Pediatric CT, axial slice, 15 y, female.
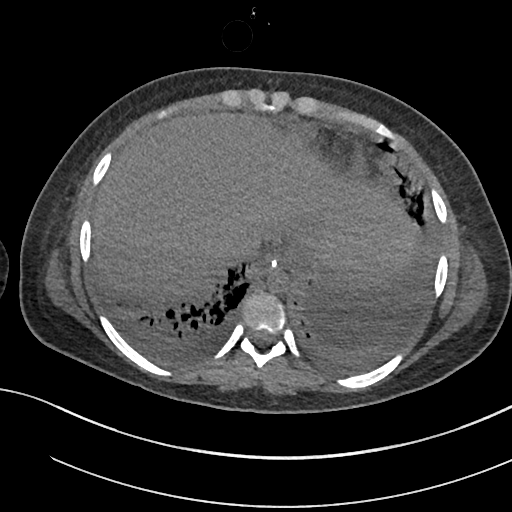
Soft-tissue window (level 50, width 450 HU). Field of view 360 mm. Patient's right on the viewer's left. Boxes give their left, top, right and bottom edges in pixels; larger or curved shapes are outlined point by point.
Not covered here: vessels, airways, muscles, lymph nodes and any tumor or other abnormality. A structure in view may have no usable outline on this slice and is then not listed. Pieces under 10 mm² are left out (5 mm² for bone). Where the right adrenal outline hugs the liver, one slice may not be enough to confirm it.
Structures:
- Liver: outline (214, 113) (247, 114) (276, 123) (293, 133) (324, 165) (361, 179) (392, 198) (408, 215) (414, 228) (416, 245) (411, 263) (395, 276) (392, 265) (370, 257) (341, 258) (328, 265) (305, 241) (274, 236) (226, 264) (192, 295) (179, 301) (134, 301) (106, 290) (96, 275) (93, 248) (96, 201) (110, 166) (130, 141) (155, 124) (183, 116)
- Right lung: outline (242, 285) (245, 286) (245, 292) (243, 296) (234, 307) (229, 308) (226, 303) (227, 295) (231, 294) (235, 288) (238, 288)
- Vertebral canal: outline (261, 329) (266, 330) (273, 335) (272, 342) (265, 348) (261, 348) (256, 345) (252, 336) (253, 333)
- Esophagus: outline (273, 252) (277, 252) (279, 254) (281, 264) (277, 269) (271, 270) (267, 266) (266, 258) (268, 254)
- Heart: outline (306, 122) (313, 123) (317, 127) (317, 138) (313, 143) (308, 143) (301, 138) (295, 131) (295, 128) (299, 124); left=330, top=141, right=347, bottom=154
- Spleen: outline (347, 259) (368, 259) (384, 264) (393, 271) (392, 281) (388, 286) (380, 289) (349, 289) (341, 285) (334, 278) (331, 272) (331, 266) (335, 262)
- Bone: outline (86, 221) (90, 227) (90, 245) (89, 254) (85, 260) (82, 257) (82, 253) (80, 250) (80, 232) (82, 225); outline (107, 154) (110, 155) (109, 165) (99, 181) (94, 183) (94, 171) (99, 162); outline (101, 317) (105, 318) (109, 322) (119, 336) (132, 349) (150, 363) (161, 370) (168, 372) (169, 374) (164, 375) (151, 372) (138, 365) (124, 354) (106, 333) (102, 325); left=158, top=111, right=167, bottom=117; outline (238, 325) (242, 327) (241, 334) (234, 344) (225, 353) (219, 357) (216, 357) (220, 350) (229, 340) (235, 328); outline (230, 91) (237, 93) (239, 96) (240, 102) (237, 105) (229, 105) (224, 102) (224, 95); outline (260, 291) (274, 296) (283, 307) (285, 319) (282, 326) (276, 331) (270, 331) (267, 329) (254, 329) (247, 324) (241, 315) (241, 306) (243, 302) (252, 294) (258, 294); outline (245, 338) (253, 346) (254, 350) (261, 355) (269, 353) (272, 348) (279, 342) (281, 342) (284, 345) (285, 349) (282, 353) (270, 358) (259, 367) (254, 359) (241, 347) (241, 343); outline (253, 90) (257, 90) (263, 93) (263, 102) (269, 106) (273, 102) (273, 95) (275, 93) (285, 93) (287, 95) (287, 99) (286, 102) (278, 110) (275, 111) (268, 109) (256, 109) (255, 104) (250, 96) (250, 93); left=284, top=330, right=297, bottom=355; outline (301, 98) (312, 99) (316, 104) (316, 108) (309, 113) (300, 111) (298, 109) (298, 101); outline (397, 356) (401, 357) (397, 365) (381, 379) (369, 385) (363, 387) (348, 387) (342, 385) (338, 381) (369, 373) (386, 364); outline (345, 112) (362, 115) (366, 118) (374, 120) (390, 131) (396, 138) (394, 140) (368, 127) (365, 127) (360, 123) (355, 123) (343, 119) (342, 116); outline (433, 190) (441, 198) (446, 208) (446, 217) (444, 221) (442, 221) (436, 213) (432, 198); outline (442, 256) (445, 257) (447, 262) (447, 275) (443, 289) (437, 295) (435, 288) (435, 277) (438, 263)
- Body surface (skin): outline (220, 66) (307, 72) (358, 82) (414, 108) (457, 145) (481, 183) (510, 248) (511, 258) (510, 310) (491, 342) (472, 361) (428, 387) (374, 405) (325, 413) (269, 415) (226, 411) (151, 393) (55, 351) (30, 330) (22, 314) (14, 274) (1, 290) (0, 250) (3, 248) (13, 261) (18, 258) (30, 213) (66, 151) (99, 114) (138, 87) (177, 72)